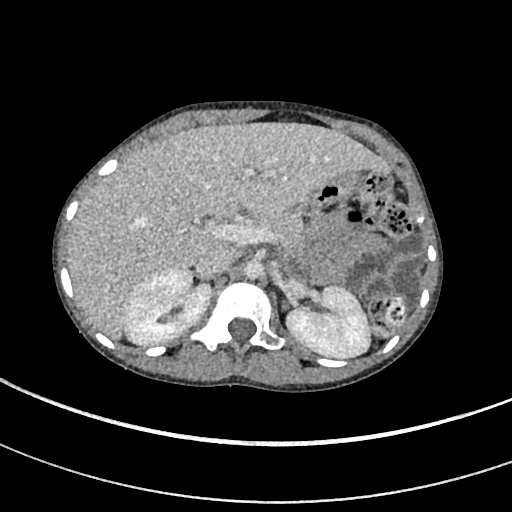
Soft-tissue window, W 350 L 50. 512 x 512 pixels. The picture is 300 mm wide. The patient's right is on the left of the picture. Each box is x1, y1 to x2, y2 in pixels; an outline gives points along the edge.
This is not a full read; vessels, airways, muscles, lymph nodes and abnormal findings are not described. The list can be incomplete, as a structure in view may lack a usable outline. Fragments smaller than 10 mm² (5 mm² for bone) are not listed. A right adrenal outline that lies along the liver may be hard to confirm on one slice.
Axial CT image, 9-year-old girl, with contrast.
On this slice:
| Organ or tissue | Where |
|---|---|
| Liver | outline [253, 122, 295, 122, 328, 128, 370, 149, 387, 164, 382, 168, 358, 166, 335, 170, 312, 185, 299, 201, 262, 224, 223, 223, 210, 228, 211, 234, 237, 245, 242, 251, 221, 274, 206, 276, 182, 264, 153, 271, 136, 282, 123, 298, 121, 337, 112, 339, 102, 333, 83, 315, 72, 288, 68, 244, 81, 204, 124, 161, 160, 139, 201, 128] |
| Right kidney | outline [175, 267, 188, 269, 194, 284, 203, 282, 209, 286, 211, 296, 204, 315, 190, 330, 171, 341, 150, 346, 132, 342, 126, 335, 123, 322, 126, 299, 149, 276] |
| Spinal canal | outline [236, 319, 250, 320, 254, 324, 254, 332, 249, 337, 243, 340, 236, 339, 229, 330, 229, 325] |
| Pancreas | outline [294, 207, 297, 208, 300, 212, 303, 219, 303, 223, 297, 244, 293, 250, 288, 252, 282, 247, 275, 232, 268, 225, 268, 223, 277, 216] |
| Small intestine | outline [349, 206, 361, 207, 392, 238, 403, 239, 416, 232, 423, 234, 425, 263, 421, 269, 419, 300, 412, 311, 400, 292, 371, 295, 363, 303, 341, 283, 311, 284, 286, 270, 283, 255, 292, 254, 297, 249, 310, 215, 317, 210] |
| Left kidney | outline [332, 285, 346, 289, 357, 299, 365, 312, 370, 332, 369, 348, 347, 359, 328, 357, 304, 346, 294, 338, 285, 324, 287, 313, 301, 305, 312, 311, 322, 311, 324, 309, 322, 290] |
| Stomach | outline [346, 170, 358, 170, 362, 176, 361, 185, 351, 196, 342, 201, 324, 207, 309, 207, 306, 205, 305, 197, 318, 183, 333, 174] |
| Large intestine | outline [372, 170, 383, 170, 392, 175, 394, 193, 398, 200, 409, 210, 412, 217, 413, 229, 409, 234, 404, 236, 389, 234, 376, 223, 365, 209, 360, 193, 367, 175]; outline [393, 294, 397, 294, 402, 298, 407, 316, 404, 322, 392, 335, 387, 338, 378, 338, 373, 335, 370, 327, 367, 310, 368, 301, 373, 297] |
| Skeleton | x1=61 y1=269 x2=72 y2=296; x1=66 y1=202 x2=77 y2=219; x1=96 y1=333 x2=113 y2=348; x1=99 y1=160 x2=116 y2=175; x1=146 y1=346 x2=165 y2=356; outline [236, 283, 253, 285, 266, 296, 270, 307, 268, 327, 276, 337, 279, 336, 284, 340, 278, 349, 253, 344, 250, 339, 257, 330, 256, 324, 249, 317, 238, 315, 227, 324, 231, 338, 226, 342, 218, 342, 214, 349, 209, 349, 200, 339, 192, 338, 194, 333, 199, 332, 208, 323, 220, 294, 227, 287]; x1=318 y1=359 x2=345 y2=367; x1=383 y1=336 x2=398 y2=352; x1=420 y1=290 x2=428 y2=306; x1=428 y1=246 x2=435 y2=260 |
| Outer skin contour | outline [221, 100, 299, 102, 359, 116, 385, 129, 415, 164, 441, 241, 441, 288, 433, 314, 423, 331, 405, 352, 378, 372, 342, 387, 307, 393, 280, 393, 235, 385, 189, 387, 164, 383, 127, 371, 110, 361, 87, 341, 68, 315, 54, 280, 52, 241, 58, 216, 73, 188, 109, 151, 154, 118, 188, 104] |